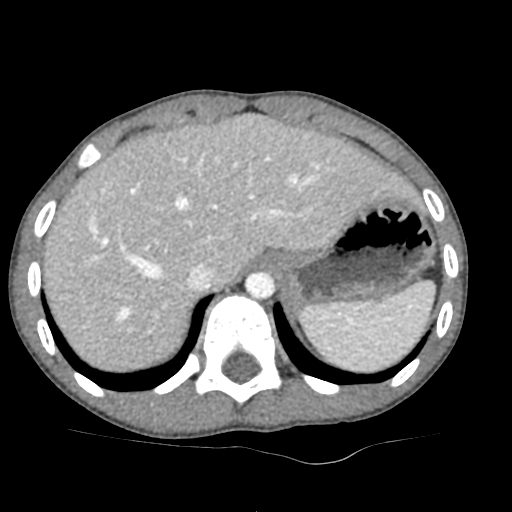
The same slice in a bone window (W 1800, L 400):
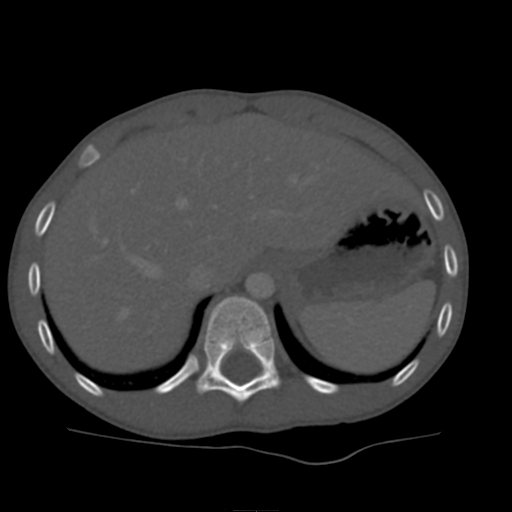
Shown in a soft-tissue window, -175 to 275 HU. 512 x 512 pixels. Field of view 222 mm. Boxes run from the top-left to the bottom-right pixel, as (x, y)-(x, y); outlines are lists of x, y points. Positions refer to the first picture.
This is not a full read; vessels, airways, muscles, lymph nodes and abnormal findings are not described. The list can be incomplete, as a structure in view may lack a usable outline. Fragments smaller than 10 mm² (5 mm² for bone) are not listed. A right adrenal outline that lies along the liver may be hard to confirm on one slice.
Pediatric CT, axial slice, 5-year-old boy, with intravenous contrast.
Anatomy:
[{"structure": "liver", "location": ["outline (244, 113) (261, 114) (284, 124) (318, 131) (356, 148) (400, 177) (417, 194) (427, 213) (399, 195) (381, 195) (363, 205) (328, 244) (307, 250) (268, 247) (217, 291) (214, 282) (218, 269) (210, 263) (195, 265) (188, 271) (185, 283) (186, 289) (193, 292) (185, 334) (172, 354) (153, 365) (127, 371) (110, 371) (87, 363) (60, 329) (45, 290) (47, 240) (66, 196) (86, 173) (126, 140) (212, 123)"]},
{"structure": "right lung", "location": ["outline (205, 298) (209, 299) (203, 311) (197, 339) (183, 364) (170, 377) (154, 387) (133, 391) (118, 391) (102, 387) (77, 371) (56, 344) (48, 323) (46, 310) (48, 310) (67, 345) (82, 362) (101, 372) (130, 374) (161, 366) (170, 361) (180, 351) (188, 337) (194, 310) (197, 304)"]},
{"structure": "spinal canal", "location": ["(224, 350)-(256, 383)"]},
{"structure": "stomach", "location": ["outline (385, 196) (401, 198) (425, 215) (435, 243) (426, 265) (411, 280) (380, 299) (310, 302) (294, 310) (283, 274) (270, 250) (305, 252) (325, 248) (360, 210)"]},
{"structure": "left lung", "location": ["outline (276, 304) (281, 307) (295, 337) (312, 356) (328, 366) (345, 372) (354, 374) (376, 374) (382, 372) (398, 365) (422, 340) (423, 342) (416, 355) (409, 362) (394, 375) (382, 381) (333, 383) (305, 373) (293, 363) (278, 335) (274, 319) (274, 307)"]},
{"structure": "spleen", "location": ["outline (420, 280) (430, 280) (434, 284) (433, 303) (425, 326) (413, 346) (384, 367) (355, 371) (336, 365) (317, 350) (302, 327) (300, 313) (310, 304) (376, 302)"]},
{"structure": "bones", "location": ["(27, 262)-(40, 296)", "(34, 201)-(55, 236)", "(37, 319)-(55, 354)", "(74, 373)-(103, 396)", "(79, 144)-(100, 166)", "outline (191, 354) (196, 356) (198, 359) (199, 369) (192, 373) (172, 390) (162, 394) (157, 393) (154, 390) (175, 375) (186, 363)", "outline (235, 295) (255, 301) (267, 316) (274, 340) (274, 365) (280, 380) (276, 388) (260, 390) (242, 402) (221, 390) (203, 393) (196, 390) (196, 382) (206, 365) (203, 337) (210, 312) (224, 298) with a hole (238, 344) (253, 354) (262, 367) (258, 375) (241, 385) (228, 379) (220, 370) (224, 358)", "(304, 376)-(338, 394)", "(391, 359)-(419, 386)", "(423, 189)-(444, 221)", "(436, 302)-(452, 337)", "(443, 244)-(458, 277)"]},
{"structure": "skin surface", "location": ["outline (191, 90) (289, 90) (331, 98) (393, 131) (425, 162) (445, 189) (457, 214) (467, 252) (463, 320) (450, 351) (438, 368) (398, 404) (377, 415) (344, 423) (270, 432) (236, 432) (198, 439) (154, 438) (117, 427) (83, 407) (46, 375) (27, 350) (12, 317) (8, 276) (14, 239) (28, 205) (70, 152) (99, 126) (148, 102)"]}]